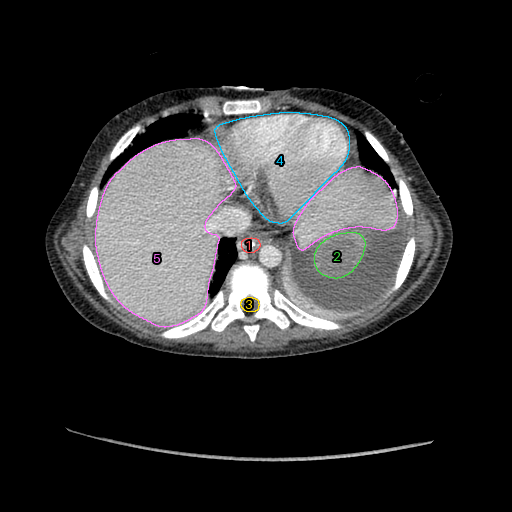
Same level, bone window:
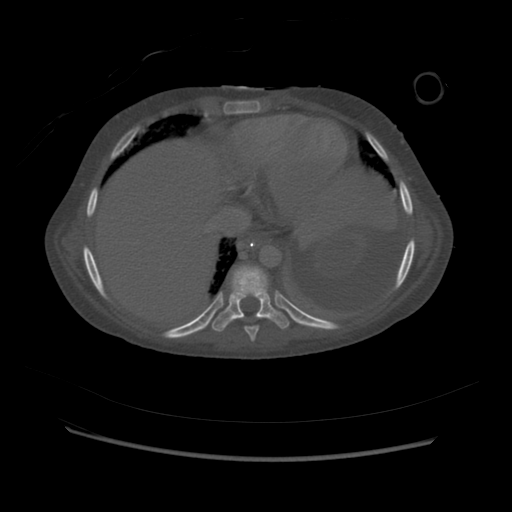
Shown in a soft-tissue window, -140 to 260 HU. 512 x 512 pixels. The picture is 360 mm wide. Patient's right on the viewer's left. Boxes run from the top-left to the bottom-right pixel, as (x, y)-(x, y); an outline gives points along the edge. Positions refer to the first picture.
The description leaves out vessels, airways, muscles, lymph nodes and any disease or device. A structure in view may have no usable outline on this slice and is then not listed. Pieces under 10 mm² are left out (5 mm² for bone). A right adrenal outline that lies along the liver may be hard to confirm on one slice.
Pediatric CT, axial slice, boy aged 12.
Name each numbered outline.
1: esophagus
2: stomach
3: vertebral canal
4: heart
5: liver
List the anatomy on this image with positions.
- Liver: outline (190, 138) (205, 140) (216, 149) (236, 186) (205, 222) (205, 229) (216, 234) (219, 240) (204, 308) (182, 323) (164, 327) (129, 311) (109, 289) (96, 252) (96, 220) (108, 182) (130, 159) (155, 144); outline (356, 166) (377, 174) (390, 187) (397, 207) (394, 226) (386, 230) (361, 226) (344, 228) (321, 237) (303, 250) (299, 249) (292, 232) (306, 204) (334, 176)
- Right lung: outline (175, 114) (193, 114) (199, 116) (199, 123) (196, 126) (189, 128) (182, 136) (162, 139) (144, 147) (128, 158) (109, 176) (106, 175) (109, 166) (133, 145) (136, 137) (142, 135) (151, 124) (161, 118); outline (224, 238) (227, 238) (233, 242) (237, 255) (235, 260) (228, 269) (221, 285) (215, 293) (212, 293) (210, 292) (210, 286) (214, 280) (213, 278) (216, 272) (216, 263) (220, 255) (219, 245) (221, 240)
- Heart: outline (279, 112) (328, 116) (341, 122) (349, 135) (349, 150) (343, 164) (282, 223) (266, 219) (247, 197) (214, 132) (216, 126) (225, 122)
- Vertebral canal: (240, 297)-(259, 311)
- Esophagus: (241, 237)-(260, 252)
- Stomach: (314, 232)-(365, 278)
- Left lung: outline (360, 136) (362, 136) (369, 143) (371, 147) (388, 166) (393, 176) (393, 184) (389, 183) (381, 174) (365, 166) (362, 163) (358, 151) (358, 138)
- Bone: outline (84, 247) (88, 248) (94, 257) (102, 280) (103, 290) (106, 294) (105, 297) (98, 291) (87, 272) (83, 259); (86, 188)-(98, 216); outline (136, 127) (138, 128) (138, 130) (130, 142) (122, 151) (113, 158) (111, 158) (110, 155) (117, 143) (125, 134); outline (220, 292) (223, 294) (223, 305) (217, 309) (209, 323) (204, 328) (186, 336) (178, 338) (170, 338) (165, 335) (167, 331) (188, 322) (200, 314) (215, 299); outline (241, 266) (255, 266) (266, 275) (266, 290) (270, 298) (271, 306) (281, 312) (287, 319) (289, 324) (286, 327) (282, 329) (275, 322) (266, 317) (257, 318) (255, 314) (259, 309) (259, 300) (248, 294) (240, 300) (239, 306) (244, 315) (242, 318) (236, 318) (230, 321) (221, 331) (212, 328) (212, 322) (228, 305) (228, 298) (233, 290) (230, 283) (233, 272); (224, 100)-(260, 113); (244, 325)-(259, 340); outline (276, 290) (306, 313) (326, 319) (333, 323) (336, 327) (331, 329) (315, 328) (300, 324) (293, 320) (284, 309) (278, 307) (275, 304) (274, 293); outline (367, 132) (384, 149) (388, 157) (386, 160) (372, 146) (366, 136); outline (412, 239) (414, 241) (414, 254) (412, 261) (404, 280) (398, 287) (396, 287) (395, 286) (397, 271) (404, 250) (409, 241); outline (400, 181) (402, 181) (405, 184) (410, 194) (413, 207) (412, 212) (410, 214) (405, 211) (401, 203) (399, 191)
- Body surface (skin): outline (217, 86) (336, 90) (367, 102) (394, 125) (441, 201) (451, 224) (452, 241) (447, 263) (436, 287) (417, 309) (378, 333) (347, 345) (300, 355) (244, 359) (238, 356) (183, 355) (144, 347) (96, 327) (72, 306) (50, 266) (46, 231) (91, 143) (109, 120) (146, 98) (180, 88)